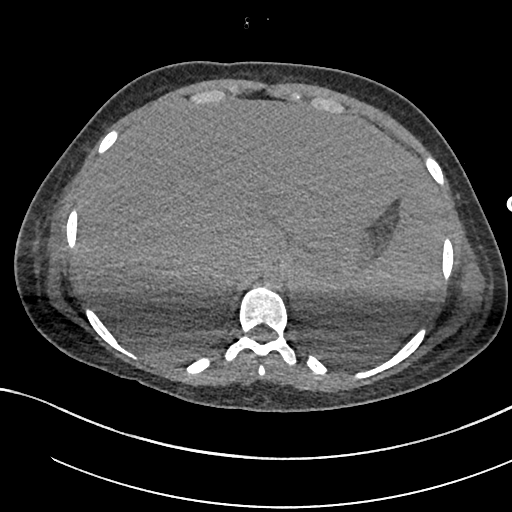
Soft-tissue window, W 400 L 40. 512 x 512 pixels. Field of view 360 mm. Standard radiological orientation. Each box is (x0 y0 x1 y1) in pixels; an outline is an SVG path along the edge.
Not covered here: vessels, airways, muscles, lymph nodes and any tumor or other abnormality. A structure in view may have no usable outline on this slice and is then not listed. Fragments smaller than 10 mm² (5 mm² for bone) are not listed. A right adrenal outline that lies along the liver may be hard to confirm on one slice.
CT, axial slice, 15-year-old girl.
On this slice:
| Structure | Location |
|---|---|
| Spinal canal | (250 324 275 343) |
| Liver | outline M236 101L288 103L357 118L417 159L440 192L426 187L407 188L360 229L291 233L287 238V250L250 275L230 295L222 334L211 347L183 363L163 367L153 365L125 348L74 290L71 262L78 235V200L92 168L133 126L175 108Z |
| Spleen | outline M420 189L435 195L442 228L439 280L423 321L395 354L370 368L342 369L323 361L310 345L296 316L290 296V267L302 266L341 275L359 272L388 249L396 234L406 196Z |
| Stomach | outline M362 231H369L373 235L376 244L375 252L367 264L349 273L300 263L294 257L289 242L290 237L293 235L344 234Z |
| Bones | (66 211 77 246); outline M88 310L97 317L113 337L116 343L121 348L130 353L133 357L116 349L94 329L88 319Z; outline M113 131L116 133V138L114 142L104 151H99V146L102 140L110 132Z; outline M203 358L207 359L209 362L204 369L194 374L190 373L187 370V368L190 365Z; (192 90 223 103); outline M256 288H265L273 292L283 303L286 323L282 336L287 346L293 352L295 361L292 364L288 363L276 349H272L263 355L257 354L249 347H244L230 360L226 358L229 348L243 337H247L260 345L274 341L279 337V334L264 321L256 323L246 331L242 327L240 321L242 301L247 293Z; (229 84 237 92); (259 366 264 374); (294 94 299 99); outline M310 356L314 357L325 368L326 370L322 374L316 373L307 364Z; (313 98 342 112); outline M422 330L424 331V333L421 341L409 355L396 364L381 371H378L365 377H357V374L372 370L390 360L414 336Z; outline M429 158L432 159L439 166L443 178L442 183L438 182L428 170L426 162Z; (442 239 453 277) |
| Skin surface | outline M197 60L287 62L334 68L374 80L416 106L439 131L459 161L493 233L510 283L509 305L499 330L489 344L452 373L410 393L365 405L304 413H262L189 403L137 381L81 363L53 345L30 320L14 275L16 241L34 195L78 133L121 88L157 68Z |